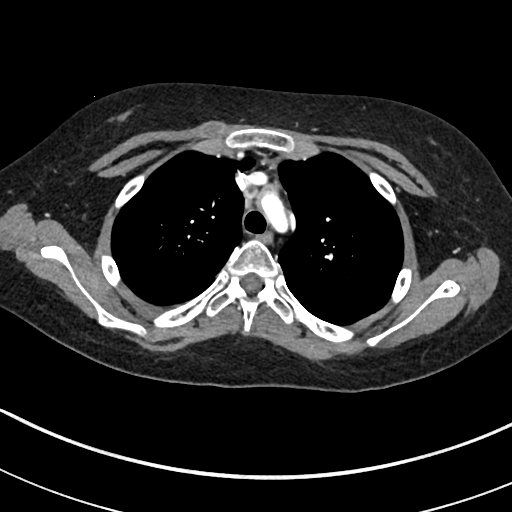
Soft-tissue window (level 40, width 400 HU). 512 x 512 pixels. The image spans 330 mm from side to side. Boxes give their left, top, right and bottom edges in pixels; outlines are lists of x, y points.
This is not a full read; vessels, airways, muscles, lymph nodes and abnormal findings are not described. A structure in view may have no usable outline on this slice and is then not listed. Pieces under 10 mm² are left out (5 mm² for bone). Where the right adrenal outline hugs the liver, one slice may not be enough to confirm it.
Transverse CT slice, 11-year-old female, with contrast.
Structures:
Right breast: outline (138, 88) (163, 89) (189, 98) (199, 107) (199, 120) (188, 127) (137, 133) (89, 160) (73, 158) (66, 148) (66, 140) (75, 118) (85, 108) (108, 96). Right lung: outline (185, 152) (235, 162) (247, 158) (252, 161) (246, 169) (237, 167) (233, 172) (233, 180) (243, 198) (241, 238) (213, 280) (200, 293) (177, 303) (153, 303) (136, 294) (122, 278) (112, 253) (112, 229) (122, 208) (141, 190) (149, 177) (169, 160). The spinal canal is at left=242, top=273, right=261, bottom=294. Esophagus: left=256, top=231, right=273, bottom=244. Left lung at outline (327, 152) (342, 156) (367, 176) (395, 211) (403, 236) (403, 259) (389, 298) (373, 313) (344, 325) (331, 323) (311, 313) (289, 289) (278, 261) (280, 250) (296, 229) (296, 217) (278, 168) (286, 160) (304, 161). The left breast is at outline (406, 117) (443, 121) (467, 139) (477, 159) (476, 182) (468, 193) (454, 196) (437, 191) (429, 174) (417, 161) (400, 147) (384, 139) (386, 129) (396, 120). The bones are at outline (52, 245) (57, 246) (63, 250) (74, 276) (94, 301) (109, 314) (125, 322) (137, 324) (141, 326) (145, 332) (138, 333) (130, 329) (103, 325) (100, 323) (98, 319) (98, 312) (95, 306) (78, 286) (69, 269) (59, 260) (55, 258) (45, 258) (41, 254) (41, 249) (43, 247); left=102, top=256, right=119, bottom=285; outline (140, 176) (143, 177) (143, 182) (140, 188) (125, 202) (117, 206) (116, 199) (124, 187) (130, 181); outline (222, 271) (224, 271) (227, 274) (225, 283) (220, 289) (211, 295) (200, 312) (188, 321) (179, 325) (169, 327) (160, 327) (156, 325) (154, 321) (158, 317) (167, 311) (182, 306) (196, 298) (216, 280); outline (233, 276) (236, 276) (238, 278) (238, 283) (245, 292) (245, 295) (241, 298) (247, 302) (257, 302) (248, 330) (244, 328) (244, 311) (240, 302) (241, 299) (239, 297) (235, 297) (232, 301) (211, 316) (208, 315) (206, 312) (210, 301) (229, 285); left=226, top=129, right=293, bottom=150; outline (254, 240) (267, 249) (278, 265) (277, 273) (269, 278) (275, 283) (281, 275) (287, 289) (310, 314) (324, 322) (351, 332) (352, 335) (348, 339) (335, 342) (314, 333) (296, 316) (293, 306) (283, 298) (293, 316) (292, 320) (287, 323) (265, 300) (259, 300) (258, 293) (265, 287) (264, 277) (254, 271) (241, 275) (230, 271) (228, 264) (235, 249) (240, 249); outline (446, 280) (452, 280) (459, 286) (459, 291) (455, 295) (451, 297) (439, 297) (430, 301) (402, 326) (385, 335) (373, 345) (371, 345) (368, 342) (370, 338) (373, 338) (385, 332) (408, 318); outline (372, 173) (378, 175) (388, 183) (395, 196) (395, 201) (390, 201) (374, 186) (370, 178) (370, 174); left=392, top=269, right=411, bottom=301. Skin surface at outline (160, 82) (196, 82) (384, 98) (425, 110) (455, 127) (481, 151) (510, 191) (510, 333) (437, 373) (380, 389) (334, 392) (289, 387) (219, 387) (165, 382) (113, 369) (69, 349) (1, 309) (1, 168) (22, 156) (91, 102) (119, 90).